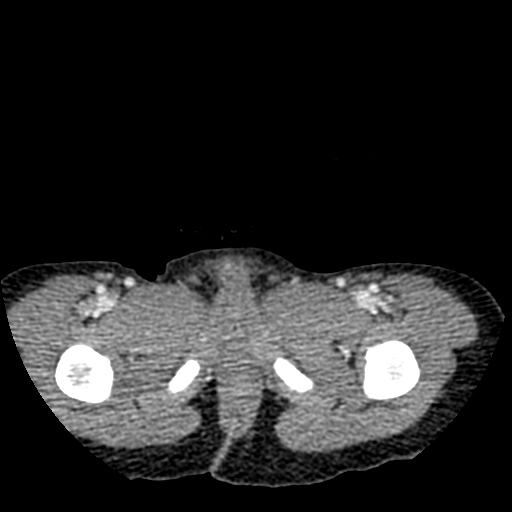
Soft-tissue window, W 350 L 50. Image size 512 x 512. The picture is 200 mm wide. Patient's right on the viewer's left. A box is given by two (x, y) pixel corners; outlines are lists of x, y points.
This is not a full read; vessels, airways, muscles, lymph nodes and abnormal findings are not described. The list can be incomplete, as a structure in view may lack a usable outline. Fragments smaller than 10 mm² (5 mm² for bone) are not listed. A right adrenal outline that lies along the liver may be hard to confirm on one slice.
CT, axial slice, male, younger than 2 years, with intravenous and oral contrast.
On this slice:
The right proximal femur is at (56, 346)-(112, 402); about 3.7 cm² on this slice. Left proximal femur at (364, 342)-(418, 398); about 3.7 cm² on this slice. Other bones at (169, 360)-(199, 392); outline (279, 358) (287, 361) (300, 373) (308, 378) (311, 381) (312, 386) (305, 391) (298, 391) (290, 388) (279, 376) (274, 367) (274, 364). The outer skin contour is at outline (225, 243) (270, 250) (317, 270) (411, 262) (442, 266) (467, 274) (490, 292) (500, 313) (497, 337) (477, 383) (446, 426) (415, 454) (318, 483) (269, 488) (237, 485) (200, 476) (151, 480) (115, 469) (65, 426) (36, 387) (1, 307) (1, 303) (5, 303) (1, 280) (33, 264) (75, 260) (108, 261) (140, 272) (153, 272) (187, 250).